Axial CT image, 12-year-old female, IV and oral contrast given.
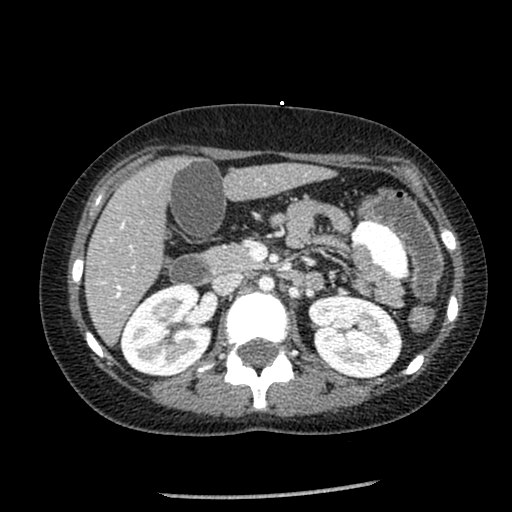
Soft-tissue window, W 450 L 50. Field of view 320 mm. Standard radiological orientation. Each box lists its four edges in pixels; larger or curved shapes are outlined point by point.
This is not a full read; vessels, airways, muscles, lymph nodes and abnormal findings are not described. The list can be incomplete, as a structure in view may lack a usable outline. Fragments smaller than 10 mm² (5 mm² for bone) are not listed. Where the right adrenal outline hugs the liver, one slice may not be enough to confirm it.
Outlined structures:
- Vertebral canal: left=238, top=338, right=278, bottom=367
- Liver: outline (175, 155) (191, 157) (176, 166) (169, 175) (161, 267) (128, 314) (114, 345) (110, 347) (94, 325) (84, 293) (84, 270) (92, 234) (109, 200) (121, 185) (146, 164); outline (282, 162) (323, 166) (336, 171) (338, 174) (309, 181) (274, 194) (237, 200) (229, 198) (226, 187) (226, 175) (228, 173) (240, 168)
- Gallbladder: outline (195, 158) (207, 159) (216, 164) (223, 179) (226, 196) (225, 212) (219, 227) (204, 238) (197, 238) (186, 233) (176, 221) (168, 202) (169, 183) (173, 171)
- Pancreas: left=204, top=243, right=261, bottom=274
- Duodenum: left=168, top=253, right=213, bottom=285; left=280, top=273, right=297, bottom=279
- Small bowel: outline (308, 199) (338, 206) (355, 222) (379, 222) (395, 234) (409, 264) (401, 308) (376, 301) (355, 288) (352, 283) (355, 268) (336, 249) (321, 245) (286, 245) (286, 228) (282, 224) (273, 225) (269, 219) (295, 202); left=295, top=271, right=324, bottom=291
- Large bowel: left=163, top=255, right=174, bottom=274; left=165, top=222, right=171, bottom=240; outline (385, 184) (400, 187) (410, 195) (437, 240) (443, 261) (443, 273) (437, 283) (436, 296) (431, 301) (423, 301) (413, 292) (410, 284) (412, 257) (396, 232) (383, 221) (359, 217) (357, 214) (361, 200) (367, 194) (377, 192) (379, 187); left=408, top=304, right=436, bottom=337
- Right kidney: outline (177, 285) (194, 288) (198, 299) (184, 316) (171, 325) (172, 331) (209, 326) (209, 343) (192, 365) (178, 373) (153, 375) (138, 371) (128, 364) (122, 354) (120, 343) (124, 326) (134, 310) (149, 296)
- Left kidney: outline (327, 296) (362, 298) (380, 306) (390, 315) (401, 334) (402, 343) (398, 357) (384, 373) (368, 378) (353, 377) (340, 373) (319, 356) (314, 346) (314, 334) (318, 326) (309, 316) (308, 308) (317, 299)
- Bone: left=72, top=259, right=82, bottom=281; left=86, top=333, right=103, bottom=356; outline (254, 292) (268, 294) (279, 301) (287, 318) (286, 333) (276, 342) (263, 337) (252, 338) (240, 344) (235, 353) (242, 364) (250, 367) (259, 377) (263, 369) (271, 365) (282, 351) (293, 373) (293, 378) (286, 382) (273, 382) (268, 386) (264, 398) (266, 404) (262, 408) (254, 406) (254, 397) (248, 385) (233, 385) (225, 381) (228, 370) (227, 359) (235, 347) (235, 343) (228, 340) (226, 318) (239, 297); left=405, top=355, right=423, bottom=373; left=442, top=231, right=455, bottom=249; left=447, top=296, right=457, bottom=320
- Body surface (skin): outline (215, 104) (282, 104) (340, 112) (378, 122) (404, 136) (428, 156) (463, 200) (475, 223) (485, 255) (485, 312) (477, 337) (461, 364) (417, 410) (380, 427) (336, 435) (272, 431) (215, 436) (165, 435) (131, 429) (111, 421) (93, 409) (63, 374) (46, 341) (39, 302) (42, 255) (60, 205) (81, 174) (128, 133) (164, 114)